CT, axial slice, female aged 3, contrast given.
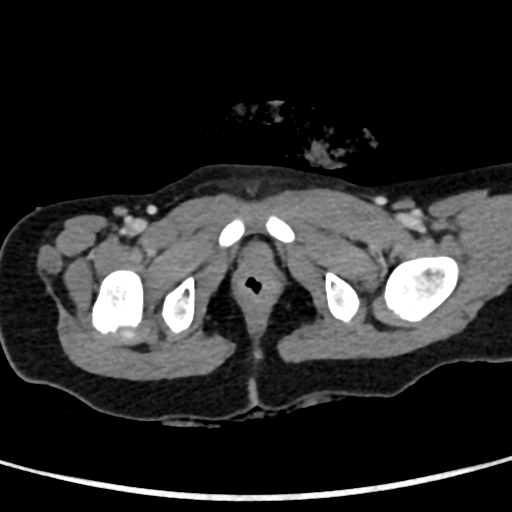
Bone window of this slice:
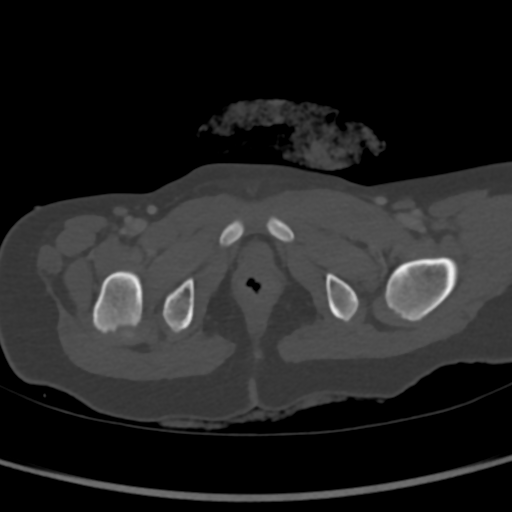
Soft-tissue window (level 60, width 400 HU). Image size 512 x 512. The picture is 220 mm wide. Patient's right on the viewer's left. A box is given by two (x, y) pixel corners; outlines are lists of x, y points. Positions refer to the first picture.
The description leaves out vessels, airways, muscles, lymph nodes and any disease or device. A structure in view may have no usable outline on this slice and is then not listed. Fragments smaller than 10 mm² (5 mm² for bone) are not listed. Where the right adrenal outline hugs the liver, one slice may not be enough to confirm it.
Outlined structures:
[{"structure": "right proximal femur", "location": ["(93, 270)-(142, 333)", "(120, 329)-(134, 337)"]},
{"structure": "rectum", "location": ["(236, 274)-(278, 303)"]},
{"structure": "urinary bladder", "location": ["(240, 241)-(272, 265)"]},
{"structure": "left proximal femur", "location": ["outline (427, 257) (452, 259) (457, 265) (456, 284) (452, 291) (422, 318) (416, 321) (404, 319) (388, 307) (385, 299) (386, 284) (392, 272) (399, 265)"]},
{"structure": "other bones", "location": ["(162, 278)-(194, 332)", "(219, 220)-(244, 245)", "(266, 216)-(294, 242)", "(326, 272)-(359, 321)"]},
{"structure": "skin surface", "location": ["outline (217, 162) (245, 170) (283, 168) (295, 174) (319, 172) (370, 185) (509, 162) (510, 362) (447, 365) (389, 397) (346, 391) (311, 397) (291, 409) (254, 411) (239, 419) (208, 423) (150, 423) (97, 411) (61, 391) (25, 379) (1, 359) (2, 235) (42, 206) (102, 194) (148, 192)"]}]